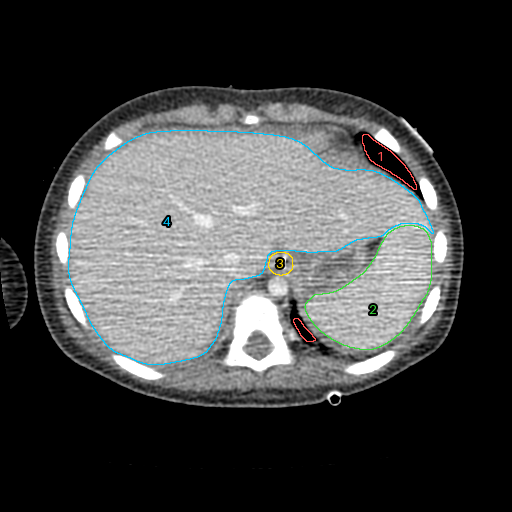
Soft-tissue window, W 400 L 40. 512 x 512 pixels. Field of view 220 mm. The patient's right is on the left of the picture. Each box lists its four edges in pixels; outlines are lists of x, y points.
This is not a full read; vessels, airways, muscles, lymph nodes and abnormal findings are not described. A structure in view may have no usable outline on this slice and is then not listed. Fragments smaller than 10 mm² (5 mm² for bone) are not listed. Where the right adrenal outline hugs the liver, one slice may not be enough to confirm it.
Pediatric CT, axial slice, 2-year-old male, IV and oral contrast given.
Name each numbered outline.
1: left lung
2: spleen
3: esophagus
4: liver
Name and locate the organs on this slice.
Spinal canal: outline (254, 330) (261, 331) (274, 346) (274, 349) (272, 351) (260, 359) (253, 357) (243, 351) (242, 349) (250, 333)
Left lung: left=293, top=318, right=315, bottom=341; outline (363, 134) (368, 134) (374, 140) (390, 150) (405, 165) (413, 177) (416, 184) (416, 189) (413, 189) (401, 179) (375, 164) (369, 159) (362, 143)
Esophagus: left=268, top=252, right=293, bottom=275
Liver: outline (170, 130) (285, 136) (301, 142) (334, 168) (379, 172) (419, 200) (433, 233) (417, 223) (401, 223) (381, 236) (357, 239) (336, 251) (272, 251) (262, 273) (236, 279) (229, 284) (217, 336) (206, 352) (164, 364) (136, 361) (113, 351) (104, 343) (74, 291) (68, 273) (71, 227) (92, 173) (109, 154) (142, 134)
Spleen: outline (404, 225) (423, 228) (431, 241) (429, 288) (410, 321) (393, 339) (373, 349) (349, 347) (325, 335) (308, 317) (304, 307) (307, 300) (314, 294) (335, 291) (361, 274) (386, 234)
Stomach: outline (355, 242) (364, 243) (369, 250) (367, 263) (357, 275) (333, 288) (318, 288) (306, 283) (305, 270) (314, 257) (318, 254) (339, 252)
Bones: left=56, top=232, right=68, bottom=263; left=65, top=288, right=85, bottom=324; left=68, top=176, right=84, bottom=207; left=105, top=133, right=121, bottom=149; left=114, top=355, right=161, bottom=379; outline (253, 294) (263, 295) (275, 307) (278, 322) (282, 328) (281, 334) (290, 356) (289, 363) (270, 365) (259, 371) (246, 365) (230, 365) (226, 362) (234, 338) (236, 309) with a hole (255, 329) (261, 330) (274, 346) (267, 356) (258, 361) (247, 355) (241, 348) (247, 337); left=246, top=116, right=257, bottom=123; left=346, top=351, right=393, bottom=374; left=375, top=129, right=399, bottom=151; left=420, top=178, right=436, bottom=209; left=421, top=287, right=439, bottom=322; left=433, top=231, right=446, bottom=262
Skin surface: outline (180, 86) (326, 88) (369, 100) (396, 114) (417, 131) (449, 184) (463, 238) (462, 273) (455, 314) (447, 335) (434, 351) (377, 385) (318, 403) (277, 408) (197, 406) (138, 393) (83, 367) (58, 346) (36, 312) (15, 312) (5, 306) (1, 301) (1, 242) (20, 253) (30, 249) (48, 188) (73, 145) (95, 122) (124, 102) (149, 92)